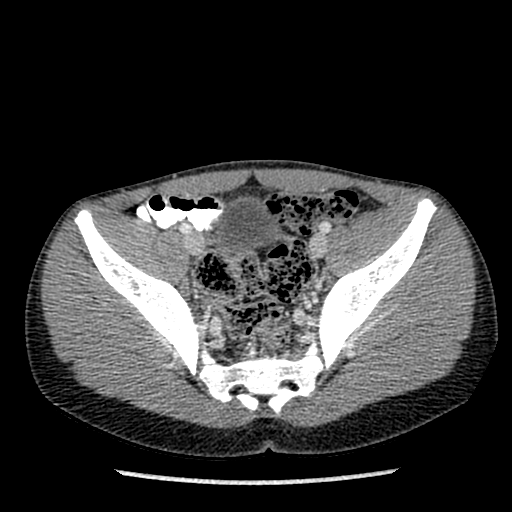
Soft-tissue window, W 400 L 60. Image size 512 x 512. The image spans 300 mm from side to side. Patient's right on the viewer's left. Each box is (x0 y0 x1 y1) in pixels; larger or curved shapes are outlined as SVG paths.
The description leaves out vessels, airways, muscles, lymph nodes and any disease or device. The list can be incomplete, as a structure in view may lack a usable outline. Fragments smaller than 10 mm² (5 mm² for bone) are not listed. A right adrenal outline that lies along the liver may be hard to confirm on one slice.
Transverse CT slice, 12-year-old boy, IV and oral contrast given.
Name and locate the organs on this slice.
- Small bowel: outline M157 191L179 197L212 194L221 199L224 206L212 227L206 233L195 230L185 219L172 223L166 229H161L156 225L145 202L149 195Z; area 7.8 cm²
- Large bowel: (136 204 151 221); outline M345 188L354 189L359 194V207L338 224L328 219L321 220L312 232L307 248L317 261V275L293 309L289 344L271 353L249 356L236 353L228 343L221 319L201 303L191 287L195 262L212 248L224 256L238 257L266 245L276 235L278 225L261 196L276 191L331 194Z; area 46.6 cm²
- Bladder: outline M240 198H252L260 202L270 213L275 224V232L266 242L251 251L242 254L223 253L214 242V231L226 205Z; area 9.2 cm²
- Bone: outline M83 210L91 215L97 231L120 257L144 273L171 285L184 300L192 321L198 327V357L194 372L174 354L173 345L164 342L136 307L101 274L75 221Z; outline M424 199H428L435 210L415 259L347 337L349 345L317 373L310 393L292 396L278 411L270 406L272 393H254L238 381L229 385L227 401L211 394L200 377L205 365L201 357L203 353L217 365L231 367L240 362L263 359L296 361L314 345L323 362L319 327L326 297L342 276L368 265L389 249Z with a hole M286 378L299 386L296 392L278 386Z; (238 394 257 409); (485 255 497 257)
- Body surface (skin): outline M254 159L311 162L421 184L439 193L452 205L484 256H498L484 259L495 297V344L477 383L459 407L409 435L352 453L327 457L265 453L244 459L210 461L157 453L118 441L68 415L45 397L34 380L28 361L24 332L25 301L38 254L64 211L78 200L105 190L197 166Z